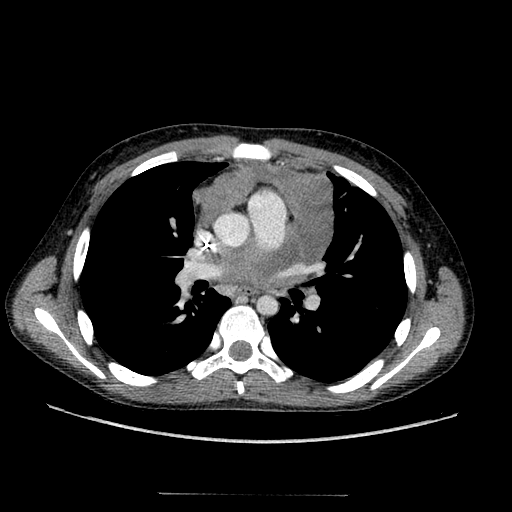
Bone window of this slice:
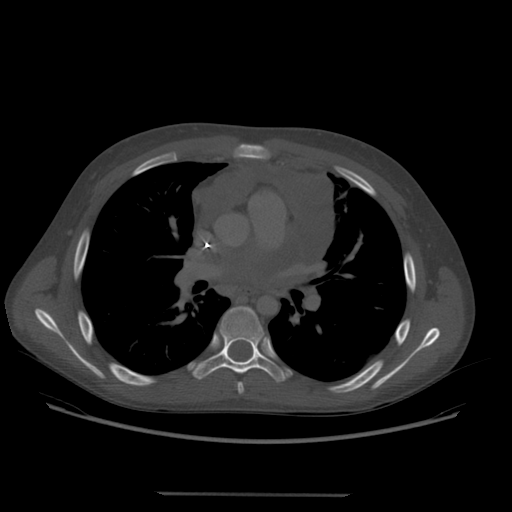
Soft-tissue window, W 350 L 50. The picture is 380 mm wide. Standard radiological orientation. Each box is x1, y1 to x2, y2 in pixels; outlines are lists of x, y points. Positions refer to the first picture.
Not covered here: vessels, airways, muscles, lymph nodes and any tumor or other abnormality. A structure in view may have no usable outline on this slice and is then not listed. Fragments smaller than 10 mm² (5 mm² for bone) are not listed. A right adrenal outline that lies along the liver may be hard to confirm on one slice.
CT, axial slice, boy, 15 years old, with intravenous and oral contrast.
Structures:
Right lung at outline [177, 162, 221, 164, 222, 167, 202, 179, 191, 191, 191, 244, 180, 255, 154, 256, 182, 261, 181, 268, 173, 277, 179, 297, 171, 305, 179, 312, 170, 321, 160, 323, 163, 326, 180, 324, 188, 316, 185, 311, 188, 303, 198, 309, 192, 288, 199, 280, 207, 285, 199, 292, 202, 296, 213, 289, 229, 300, 229, 306, 217, 320, 209, 342, 196, 357, 176, 369, 147, 375, 127, 367, 100, 344, 82, 299, 82, 272, 92, 229, 108, 199, 131, 178, 151, 168] with a hole [171, 215, 176, 218, 180, 236, 177, 240, 172, 236, 167, 221]; area 110.3 cm². Vertebral canal at outline [240, 339, 249, 342, 252, 350, 251, 355, 244, 361, 237, 361, 233, 359, 228, 353, 230, 345, 234, 341]. The esophagus is at outline [238, 285, 248, 285, 255, 289, 256, 293, 252, 296, 239, 294, 237, 292]; area 1.1 cm². The left lung is at outline [334, 176, 371, 197, 389, 217, 401, 245, 405, 308, 385, 346, 368, 357, 360, 369, 342, 379, 321, 381, 293, 369, 280, 358, 272, 344, 268, 325, 280, 311, 283, 299, 293, 309, 288, 318, 293, 326, 307, 311, 314, 312, 320, 306, 322, 298, 314, 281, 330, 271, 324, 257, 336, 229] with a hole [346, 190, 348, 192, 344, 198, 335, 199] with a hole [360, 232, 364, 235, 363, 243, 354, 258, 343, 264] with a hole [339, 273, 351, 273, 354, 277, 343, 278] with a hole [316, 324, 322, 329, 320, 334, 315, 330]; area 83.0 cm². Bone: outline [36, 308, 46, 311, 53, 318, 65, 339, 85, 360, 95, 366, 103, 374, 104, 377, 98, 376, 83, 364, 74, 355, 65, 341, 57, 333, 46, 328, 38, 320, 34, 312]; outline [84, 231, 87, 231, 88, 233, 87, 250, 83, 261, 83, 265, 76, 278, 74, 276, 73, 271, 74, 255, 77, 243]; outline [80, 311, 87, 316, 92, 326, 92, 338, 90, 343, 88, 343, 84, 339, 80, 330, 78, 323, 78, 313]; outline [111, 363, 122, 366, 142, 376, 149, 377, 154, 381, 147, 385, 132, 385, 125, 383, 119, 380, 112, 373, 109, 367]; outline [172, 152, 175, 153, 175, 160, 166, 161, 154, 165, 134, 175, 132, 174, 133, 171, 145, 161]; outline [237, 306, 249, 307, 255, 313, 263, 335, 269, 339, 275, 354, 274, 358, 268, 355, 266, 357, 284, 372, 285, 369, 291, 371, 291, 374, 282, 381, 276, 381, 267, 372, 259, 368, 250, 368, 238, 373, 228, 367, 221, 367, 200, 379, 195, 377, 192, 374, 193, 371, 188, 368, 190, 363, 197, 364, 222, 349, 224, 346, 220, 333, 222, 319, 230, 309] with a hole [239, 339, 245, 340, 252, 347, 252, 355, 245, 361, 236, 361, 228, 355, 230, 345] with a hole [260, 340, 262, 341, 262, 348, 266, 354, 265, 356, 257, 348, 257, 344]; x1=211 y1=334 x2=219 y2=347; outline [241, 144, 262, 146, 267, 150, 269, 156, 264, 159, 234, 156, 235, 149]; x1=237 y1=382 x2=243 y2=393; outline [378, 360, 382, 361, 382, 366, 379, 371, 369, 381, 358, 388, 346, 392, 335, 392, 329, 389, 330, 387, 343, 384, 349, 381]; outline [335, 166, 350, 170, 362, 177, 374, 189, 375, 194, 372, 195, 355, 184, 341, 174, 335, 168]; outline [431, 327, 436, 327, 440, 331, 440, 334, 437, 339, 431, 345, 422, 348, 416, 352, 405, 365, 383, 383, 373, 389, 372, 385, 379, 378, 400, 364, 419, 345, 426, 332]; outline [406, 319, 408, 319, 410, 322, 409, 330, 406, 338, 399, 345, 395, 338, 395, 332, 398, 326]; outline [407, 253, 412, 257, 416, 272, 416, 284, 413, 291, 410, 289, 406, 282, 404, 272, 404, 258]. Body surface (skin): outline [178, 124, 322, 130, 367, 144, 401, 166, 422, 190, 453, 237, 471, 285, 471, 332, 452, 368, 426, 387, 366, 411, 151, 412, 104, 399, 39, 360, 12, 331, 6, 309, 6, 296, 12, 281, 78, 178, 99, 155, 131, 136].